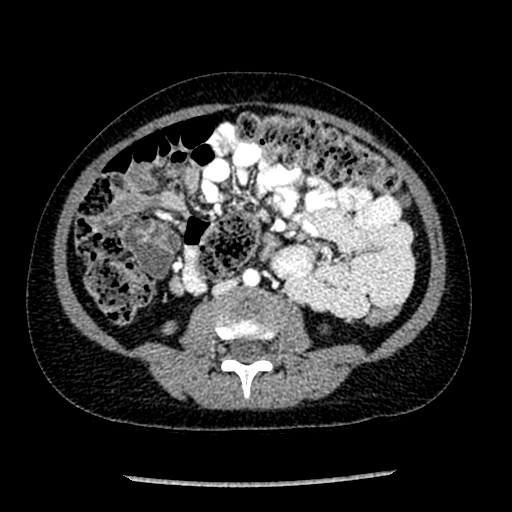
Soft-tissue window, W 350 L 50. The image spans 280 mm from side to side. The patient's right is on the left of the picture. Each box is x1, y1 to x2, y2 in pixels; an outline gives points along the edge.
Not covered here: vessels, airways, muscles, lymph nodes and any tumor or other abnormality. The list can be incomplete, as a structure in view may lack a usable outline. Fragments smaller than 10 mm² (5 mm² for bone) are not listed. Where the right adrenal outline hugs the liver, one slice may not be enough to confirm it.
Pediatric CT, axial slice, 5 y, boy, IV and oral contrast given.
Structures:
The small intestine is at outline [220, 111, 231, 115, 230, 123, 237, 137, 253, 143, 269, 161, 289, 169, 300, 168, 336, 189, 342, 186, 363, 188, 373, 198, 386, 195, 398, 204, 400, 219, 413, 232, 409, 248, 415, 266, 411, 288, 401, 303, 372, 305, 361, 317, 347, 319, 291, 300, 284, 291, 281, 278, 270, 265, 283, 247, 291, 243, 303, 245, 316, 254, 319, 262, 333, 264, 344, 255, 332, 241, 308, 235, 296, 222, 282, 218, 267, 197, 256, 195, 253, 176, 241, 187, 233, 172, 222, 185, 224, 196, 216, 203, 207, 203, 199, 189, 188, 191, 180, 185, 174, 187, 175, 193, 185, 198, 192, 214, 211, 222, 197, 242, 193, 257, 195, 273, 205, 284, 206, 291, 198, 295, 176, 294, 168, 275, 156, 278, 141, 267, 114, 222, 114, 209, 125, 190, 124, 184, 118, 175, 103, 171, 102, 166, 121, 148, 154, 130]. The large intestine is at outline [104, 175, 113, 176, 119, 185, 106, 216, 106, 226, 121, 240, 156, 290, 152, 307, 125, 325, 111, 322, 92, 299, 84, 282, 74, 242, 76, 210, 92, 184]; outline [238, 211, 246, 211, 255, 216, 260, 227, 277, 238, 277, 249, 265, 262, 252, 257, 231, 277, 210, 281, 199, 273, 196, 266, 200, 242, 214, 223]; outline [246, 111, 261, 115, 294, 114, 350, 134, 381, 154, 401, 174, 409, 196, 408, 204, 364, 185, 332, 182, 303, 167, 271, 159, 255, 142, 238, 132, 236, 119]; x1=364 y1=306 x2=400 y2=327. Right kidney at x1=162 y1=320 x2=176 y2=335. The skeleton is at outline [244, 323, 247, 323, 250, 326, 253, 325, 256, 328, 253, 331, 245, 333, 239, 331, 235, 333, 233, 337, 228, 339, 222, 338, 216, 331, 217, 327, 221, 327, 229, 329, 233, 332, 236, 326]; outline [228, 359, 235, 360, 244, 365, 250, 365, 256, 361, 265, 360, 272, 365, 272, 368, 269, 371, 258, 370, 255, 373, 251, 379, 249, 395, 246, 397, 244, 395, 242, 381, 239, 375, 234, 370, 225, 371, 221, 368, 222, 363]. The outer skin contour is at outline [226, 71, 298, 74, 347, 92, 391, 124, 420, 155, 443, 188, 459, 223, 467, 253, 471, 321, 465, 352, 452, 380, 433, 401, 414, 413, 333, 429, 178, 433, 116, 423, 86, 413, 62, 397, 42, 372, 28, 332, 26, 282, 36, 228, 57, 182, 83, 148, 134, 104, 182, 80].